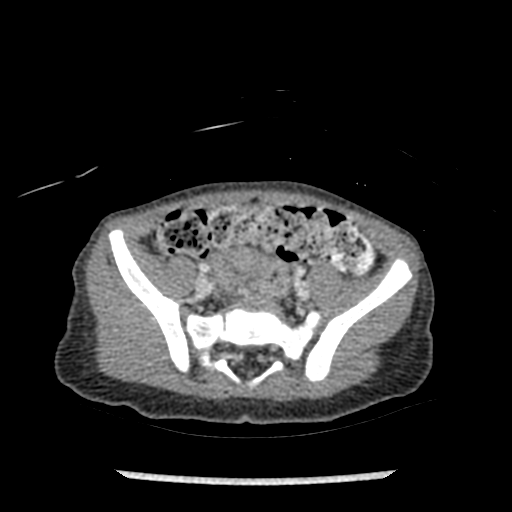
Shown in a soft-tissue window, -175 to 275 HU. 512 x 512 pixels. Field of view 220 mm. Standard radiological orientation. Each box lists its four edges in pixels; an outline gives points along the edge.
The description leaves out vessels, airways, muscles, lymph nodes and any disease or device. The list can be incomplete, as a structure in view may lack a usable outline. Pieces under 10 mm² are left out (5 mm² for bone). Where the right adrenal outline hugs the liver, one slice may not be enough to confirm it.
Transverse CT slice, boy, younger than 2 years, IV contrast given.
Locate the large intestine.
Outline (241, 205) (321, 206) (337, 210) (355, 225) (373, 248) (373, 264) (359, 275) (347, 275) (324, 259) (288, 265) (289, 292) (285, 296) (274, 297) (252, 290) (249, 284) (253, 274) (226, 249) (213, 251) (202, 262) (186, 254) (166, 255) (156, 245) (156, 225) (171, 208).
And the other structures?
- Urinary bladder: left=211, top=253, right=251, bottom=285
- Skeleton: outline (118, 229) (123, 233) (125, 244) (143, 274) (162, 295) (178, 304) (178, 324) (187, 347) (187, 367) (184, 371) (178, 368) (172, 360) (165, 336) (153, 314) (128, 287) (118, 269) (109, 238) (109, 234); outline (235, 309) (247, 312) (269, 312) (292, 330) (303, 326) (311, 312) (316, 312) (319, 319) (301, 353) (295, 359) (288, 357) (280, 345) (271, 342) (241, 345) (219, 339) (205, 348) (197, 347) (192, 343) (186, 331) (189, 315) (211, 318) (220, 315) (225, 322) (226, 314); left=213, top=359, right=239, bottom=381; outline (276, 361) (279, 361) (282, 364) (281, 369) (268, 374) (253, 385) (250, 384) (254, 379) (259, 377) (269, 369); outline (397, 259) (403, 260) (407, 264) (411, 277) (385, 301) (371, 309) (347, 329) (334, 351) (326, 375) (320, 380) (312, 381) (306, 375) (306, 362) (321, 333) (333, 318) (368, 296) (379, 285)
- Outer skin contour: outline (254, 180) (290, 181) (318, 188) (389, 220) (412, 236) (424, 256) (433, 285) (433, 353) (423, 382) (407, 395) (334, 421) (286, 425) (231, 425) (156, 419) (89, 400) (67, 387) (56, 370) (56, 351) (70, 305) (76, 260) (96, 227) (117, 211) (191, 187)